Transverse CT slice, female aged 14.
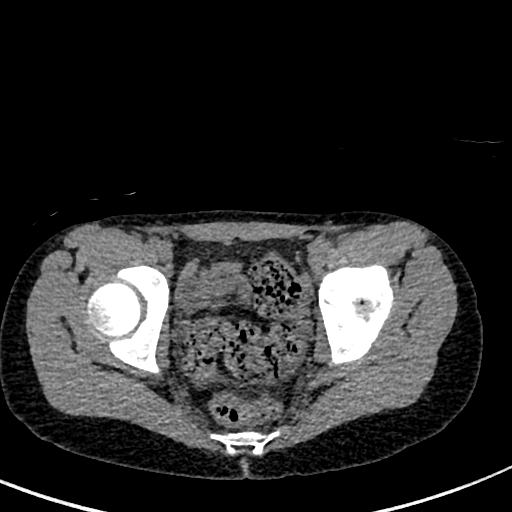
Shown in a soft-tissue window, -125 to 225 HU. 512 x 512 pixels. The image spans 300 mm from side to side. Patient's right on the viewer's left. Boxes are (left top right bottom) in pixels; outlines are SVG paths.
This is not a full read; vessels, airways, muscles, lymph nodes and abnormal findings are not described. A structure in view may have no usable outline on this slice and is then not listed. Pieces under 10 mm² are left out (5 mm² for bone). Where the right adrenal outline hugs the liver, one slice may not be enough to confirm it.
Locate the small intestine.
Outline M232 260H239L241 263L242 274L249 290L248 298L235 304L196 312L186 311L182 307V295L187 279L203 266Z.
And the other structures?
Right femoral head: (86 283 140 337)
Large intestine: outline M268 248L280 251L293 264L307 290L308 346L303 362L284 383L255 386L233 379L218 351L217 383L202 390L193 388L176 358L179 321L185 317L221 315L234 321L248 319L257 322L265 333L267 323L251 305L246 267L255 254Z; (253 390 284 424)
Rectum: (209 389 259 429)
Other bones: outline M137 266H147L157 270L165 278L168 288L167 307L161 321L155 350V363L158 369L156 372L126 363L112 352L109 345L113 341L131 338L146 319L147 300L135 285L118 276L121 270Z; outline M243 432H253L261 436H268L274 432H278V434L268 440L263 445L260 453H254L253 451L255 446L247 442H244L239 445L231 443L229 446L234 450L232 453L228 450L227 445L224 442L219 439L211 437L212 434L227 436L229 434H237Z; outline M374 265L381 266L386 271L392 292L391 306L367 351L357 359L336 363L332 360L320 309V286L325 276L341 268Z
Skin surface: outline M202 210L307 214L384 212L413 220L439 236L455 252L469 275L483 330L479 374L464 407L433 436L381 461L340 471L263 481L189 479L130 469L70 453L37 437L11 412L1 399L0 389L1 307L25 261L48 238L80 222L120 214H173Z